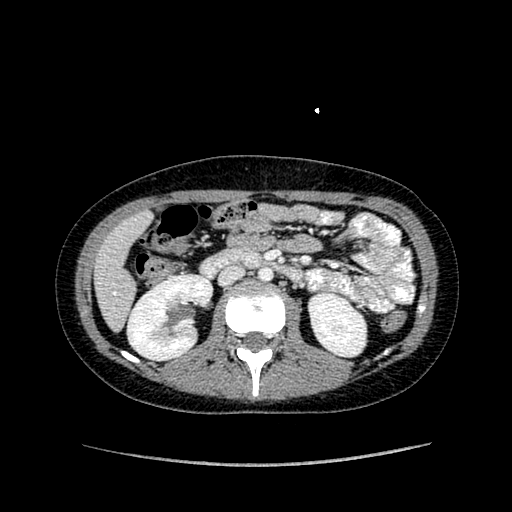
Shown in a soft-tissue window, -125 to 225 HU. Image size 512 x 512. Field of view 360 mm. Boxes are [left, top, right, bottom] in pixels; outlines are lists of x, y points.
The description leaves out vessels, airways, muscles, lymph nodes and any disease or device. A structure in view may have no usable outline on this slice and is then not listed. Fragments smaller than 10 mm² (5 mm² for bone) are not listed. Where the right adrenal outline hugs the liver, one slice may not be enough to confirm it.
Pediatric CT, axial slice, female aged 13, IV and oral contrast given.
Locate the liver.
Outline 148,209 153,212 153,216 131,244 123,262 123,268 135,282 135,292 125,321 116,333 105,321 96,296 94,286 96,256 103,240 113,228 129,216.
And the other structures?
- Right kidney: outline 183,274 201,276 212,285 211,296 204,305 186,301 171,307 167,312 173,326 189,324 195,327 197,336 194,344 182,355 168,360 157,361 139,354 130,345 126,333 128,318 134,304 158,284
- Large intestine: outline 239,198 248,198 255,202 253,211 240,226 230,230 217,229 205,219 201,219 187,240 189,249 183,254 177,253 173,256 181,262 182,267 152,285 145,285 132,268 131,259 141,250 142,236 157,222 164,209 177,204 215,206; [381, 310, 407, 333]
- Duodenum: outline 230,248 250,249 270,262 297,268 302,272 302,278 299,281 294,281 265,264 262,264 257,268 252,268 243,263 231,263 225,265 211,279 205,277 199,272 198,268 205,259 217,252
- Small intestine: outline 261,203 279,206 307,204 323,210 342,211 344,218 338,223 324,226 304,221 277,220 271,222 270,229 264,232 277,239 288,238 296,233 307,234 322,244 323,248 314,252 301,253 277,248 259,250 245,246 228,246 226,244 228,235 237,231 251,218; outline 361,212 368,212 400,231 401,241 411,253 415,274 415,294 411,304 395,305 382,314 358,305 336,291 308,290 305,272 311,268 327,268 349,277 370,273 351,257 370,245 367,239 355,237 345,242 335,241
- Spinal canal: [244, 331, 265, 350]
- Left kidney: outline 320,292 332,292 342,296 363,317 366,324 366,338 364,346 358,354 352,357 344,357 332,353 321,344 314,334 309,318 308,302 312,296
- Skeleton: [122, 352, 138, 362]; [225, 296, 285, 336]; outline 239,347 248,349 252,353 257,353 263,349 270,349 272,351 271,357 262,365 260,369 258,391 257,395 255,396 252,393 252,375 249,366 244,360 238,357 236,352
- Outer skin contour: outline 236,154 306,158 373,172 411,190 439,218 449,235 457,261 457,309 442,351 413,385 373,405 336,413 187,413 127,397 100,379 77,355 60,323 55,291 58,257 77,220 102,197 141,176 184,162